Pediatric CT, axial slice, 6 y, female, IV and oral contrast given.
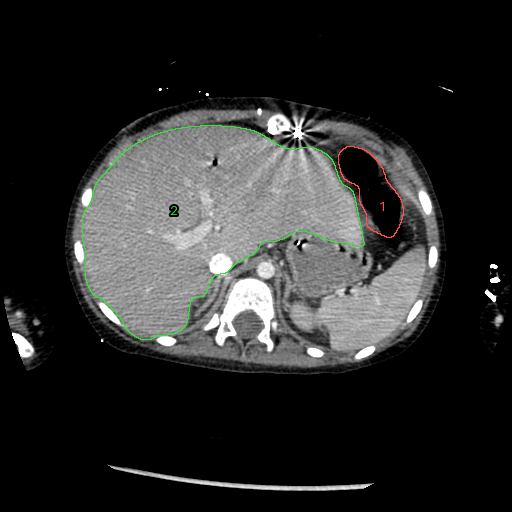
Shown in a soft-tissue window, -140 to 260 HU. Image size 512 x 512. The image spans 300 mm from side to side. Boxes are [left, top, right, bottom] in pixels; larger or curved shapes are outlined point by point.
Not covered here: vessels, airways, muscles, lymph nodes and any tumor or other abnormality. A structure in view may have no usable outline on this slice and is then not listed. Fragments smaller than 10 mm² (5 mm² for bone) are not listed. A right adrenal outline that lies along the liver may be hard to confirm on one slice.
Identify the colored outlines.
1: large intestine
2: liver
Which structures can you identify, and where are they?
Liver: outline 200,125 246,128 285,148 312,147 326,153 332,159 341,182 353,191 364,244 355,246 334,242 306,231 296,231 276,241 264,241 253,254 237,262 227,272 215,275 203,296 191,300 187,322 180,331 140,339 124,327 116,313 101,298 93,295 87,285 82,215 90,203 96,182 126,149 160,132; 126.8 cm²
Spinal canal: [234, 312, 262, 335]
Stomach: outline 296,234 311,235 332,244 343,244 364,250 371,258 367,275 354,284 340,286 323,295 300,293 286,255 286,246; 13.0 cm²
Left kidney: [290, 303, 316, 327]; 1.6 cm²
Spleen: outline 422,242 426,250 425,273 419,291 400,323 376,343 356,348 331,348 329,330 318,317 320,302 325,298 368,288 376,275 405,251; 20.6 cm²
Large intestine: outline 346,146 362,148 369,152 379,162 387,181 400,197 403,215 393,236 386,237 367,226 366,214 359,201 359,189 344,179 340,172 338,154; 11.4 cm²
Bones: [13, 334, 32, 356]; [74, 241, 84, 262]; [82, 189, 91, 205]; [99, 302, 119, 323]; [157, 336, 175, 345]; outline 247,278 259,280 270,290 273,308 273,316 269,321 269,338 273,344 270,350 268,350 267,344 260,341 257,337 264,328 264,324 259,315 251,308 246,308 233,317 231,324 236,333 233,336 227,336 221,344 216,340 219,324 209,329 204,328 214,314 217,314 219,317 224,312 229,295 235,285 240,280; [307, 347, 323, 357]; [355, 346, 374, 358]; [407, 300, 421, 322]; [419, 191, 431, 212]; [428, 246, 437, 267]
Skin surface: [6, 294, 53, 365]; outline 208,96 267,96 348,112 388,128 413,149 439,203 447,258 435,308 422,332 408,347 384,361 342,373 236,373 128,353 107,343 94,330 72,287 64,254 66,223 78,183 94,157 127,124 159,108; [480, 293, 505, 339]